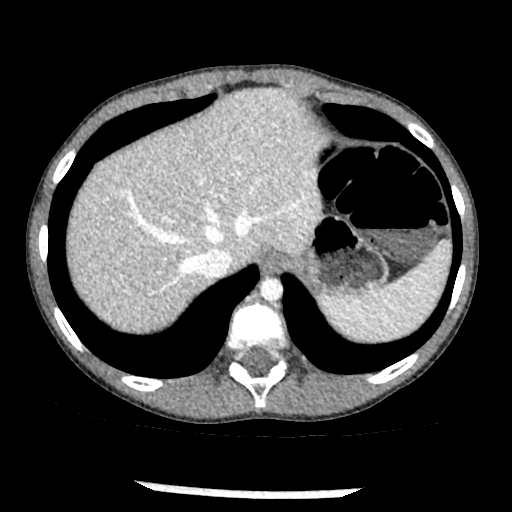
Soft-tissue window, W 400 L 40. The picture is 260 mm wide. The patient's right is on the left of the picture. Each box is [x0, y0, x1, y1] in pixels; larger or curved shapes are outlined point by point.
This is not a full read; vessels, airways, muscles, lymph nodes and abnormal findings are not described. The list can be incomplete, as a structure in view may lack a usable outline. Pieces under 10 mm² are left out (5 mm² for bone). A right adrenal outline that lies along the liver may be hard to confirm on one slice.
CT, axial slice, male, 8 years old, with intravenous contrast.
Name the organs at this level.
Right lung, liver, spinal canal, esophagus, left lung, stomach, large intestine and spleen.
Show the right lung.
Outline 207,96 213,97 204,107 156,127 94,161 81,180 67,212 63,257 71,289 98,322 117,334 136,338 161,336 171,330 207,290 251,266 257,269 254,285 231,310 221,346 202,369 178,377 137,375 111,365 91,351 72,328 56,300 48,272 48,222 52,199 82,147 111,120 149,104.
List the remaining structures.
Liver: outline 249,88 274,88 293,96 328,133 313,159 313,179 320,212 310,229 303,252 294,254 262,243 246,263 231,271 232,257 224,248 186,256 178,262 177,268 185,273 199,273 207,281 167,325 151,332 138,332 108,323 76,289 68,262 70,219 85,183 102,162 120,150 200,114 236,91
Spinal canal: outline 255,348 260,348 267,351 272,358 270,366 262,372 250,371 244,365 242,360 246,352
Esophagus: outline 273,251 278,251 285,255 289,260 288,264 284,267 280,265 275,265 270,272 263,271 261,269 262,263 266,256
Left lung: outline 328,104 358,106 384,114 428,148 446,178 461,228 459,263 449,301 435,330 404,357 380,369 358,373 327,371 313,363 294,342 284,314 283,276 288,274 303,287 327,327 344,342 356,346 379,346 409,338 432,317 446,291 454,259 452,214 438,174 422,156 395,139 369,139 345,133 325,113
Stomach: outline 326,214 342,218 384,257 388,274 382,284 360,292 340,294 323,291 311,283 307,265 309,239 314,224
Large intestine: outline 327,143 391,143 416,156 431,170 442,190 449,219 447,232 414,262 400,262 383,253 321,196 316,184 315,164 320,149
Spleen: outline 445,238 451,243 445,284 431,312 415,329 385,341 361,342 343,335 330,321 318,300 320,294 347,296 385,286 415,267
Skeleton: [38, 227, 47, 258]; [54, 152, 73, 181]; [54, 310, 80, 348]; outline 126,376 135,376 157,380 159,381 160,385 151,391 141,391 125,383 123,379; outline 254,304 265,306 276,314 280,322 282,336 280,338 272,337 265,342 248,344 243,341 238,347 231,346 229,342 236,313 240,309; outline 280,362 283,362 285,365 283,375 269,388 264,397 264,404 260,407 256,404 255,397 252,392 246,386 235,379 230,373 230,367 232,364 235,363 242,367 252,378 263,378 267,376 272,368; outline 412,355 415,356 414,362 407,369 395,377 382,383 374,383 370,380 372,376 378,374 389,366; [409, 124, 432, 146]; [452, 188, 463, 212]; [452, 267, 465, 304]
Outer skin contour: outline 247,64 301,66 364,86 400,102 418,115 440,140 463,176 473,201 477,229 475,284 469,305 453,337 416,379 374,405 343,417 323,421 252,419 198,424 146,411 102,387 73,362 50,330 31,286 26,260 26,232 32,203 51,160 85,118 112,96 139,84 199,68